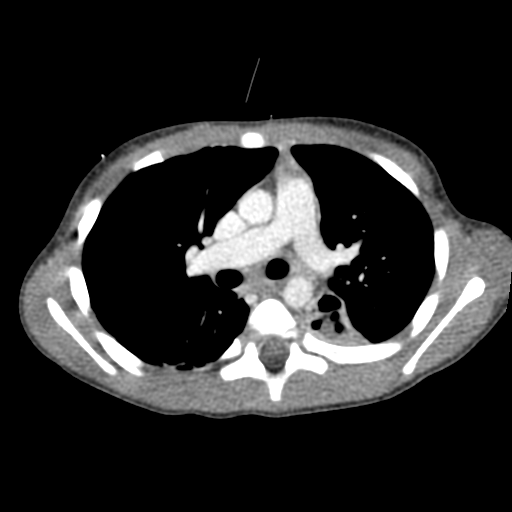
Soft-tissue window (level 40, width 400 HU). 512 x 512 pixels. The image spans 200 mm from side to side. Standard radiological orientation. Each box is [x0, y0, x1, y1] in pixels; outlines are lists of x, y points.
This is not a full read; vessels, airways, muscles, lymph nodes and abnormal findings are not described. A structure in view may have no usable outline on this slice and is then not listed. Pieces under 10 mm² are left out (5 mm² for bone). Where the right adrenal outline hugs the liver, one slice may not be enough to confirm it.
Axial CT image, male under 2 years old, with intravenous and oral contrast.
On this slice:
[{"structure": "vertebral canal", "location": ["outline 268,336 278,337 285,344 287,350 287,357 280,367 271,368 260,359 260,347 263,341"]},
{"structure": "right lung", "location": ["outline 218,146 266,149 267,171 215,221 209,234 204,234 206,206 203,206 196,226 199,237 183,253 184,273 188,280 205,276 218,288 216,276 219,272 237,272 241,280 229,289 237,300 244,302 247,316 242,329 214,359 206,359 200,365 183,359 174,363 151,363 123,345 98,318 82,266 84,245 106,201 129,176 171,158"]},
{"structure": "left lung", "location": ["outline 318,144 345,148 379,166 416,198 431,223 434,269 429,287 410,320 381,341 371,341 353,325 341,298 336,310 341,325 339,330 319,308 324,296 336,294 329,285 336,269 351,263 359,254 361,243 355,241 348,246 337,243 331,248 324,241 320,228 322,213 314,184 292,153 294,146"]},
{"structure": "esophagus", "location": ["[263, 280, 283, 296]"]},
{"structure": "bone", "location": ["outline 49,298 51,298 57,303 66,317 90,347 101,358 113,367 115,370 113,374 107,372 101,367 72,335 54,319 48,307 47,300", "[66, 267, 88, 314]", "[78, 200, 100, 244]", "outline 97,332 109,336 136,357 140,362 140,364 137,367 140,374 137,375 128,371 115,361 108,354 96,336", "[134, 151, 162, 169]", "outline 250,342 254,344 258,359 269,378 275,378 285,373 285,365 290,354 290,346 294,342 303,353 321,358 327,364 327,368 323,373 303,368 295,370 285,379 281,388 280,398 273,400 270,397 268,384 265,380 251,376 227,380 224,379 220,373 223,368 235,362 244,354 245,347", "[222, 339, 240, 358]", "[242, 132, 263, 147]", "outline 267,299 277,300 290,314 295,322 292,328 296,332 296,335 294,337 283,337 275,333 262,334 252,326 249,321 252,312 256,306", "outline 308,332 319,340 338,346 363,346 397,343 400,347 395,352 382,359 370,362 339,363 322,354 308,350 303,344 304,336", "outline 374,155 378,155 388,159 405,172 415,184 417,193 412,191 390,174 374,158", "outline 474,277 478,277 483,281 484,288 482,293 468,302 453,316 422,352 417,359 412,371 407,374 405,373 403,371 404,366 454,306 466,284", "[411, 294, 438, 336]", "[435, 230, 448, 279]"]},
{"structure": "body surface (skin)", "location": ["outline 308,116 358,120 403,136 429,158 448,195 462,211 510,234 511,282 506,302 510,302 510,306 470,351 409,389 374,403 284,417 213,418 159,413 128,403 77,379 35,346 20,316 22,283 31,264 56,229 77,187 105,155 132,138 178,124"]}]